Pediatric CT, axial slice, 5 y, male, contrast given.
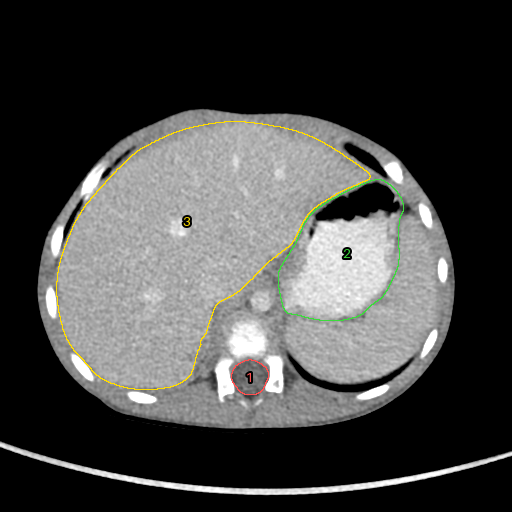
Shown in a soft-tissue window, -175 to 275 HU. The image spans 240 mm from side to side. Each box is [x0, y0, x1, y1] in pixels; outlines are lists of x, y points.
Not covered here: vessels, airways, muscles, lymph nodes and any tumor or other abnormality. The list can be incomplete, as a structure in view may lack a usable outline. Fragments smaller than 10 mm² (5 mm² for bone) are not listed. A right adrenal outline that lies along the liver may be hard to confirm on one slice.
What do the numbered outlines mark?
1: spinal canal
2: stomach
3: liver
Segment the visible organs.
- Spinal canal: [231, 359, 268, 394]
- Left lung: [357, 153, 375, 166]
- Liver: outline 224,121 262,123 302,132 339,151 366,170 370,177 315,207 288,247 239,291 215,306 191,374 185,380 157,389 134,389 110,383 96,375 73,350 60,321 57,272 72,226 90,198 137,150 185,128; about 106.7 cm² on this slice
- Spleen: outline 408,215 417,217 423,224 435,257 438,309 432,328 414,354 378,377 348,382 312,373 289,349 284,337 284,322 289,317 323,322 352,320 387,297 400,263 401,223; about 25.6 cm² on this slice
- Stomach: outline 374,179 390,184 403,203 398,226 398,266 387,290 362,314 348,319 319,320 287,313 280,298 278,271 304,222 328,200; about 28.4 cm² on this slice
- Right adrenal gland: [200, 326, 213, 361]
- Skeleton: [46, 287, 56, 317]; [51, 226, 62, 255]; [71, 354, 93, 380]; [81, 164, 103, 198]; [128, 391, 156, 403]; [215, 358, 234, 401]; [228, 322, 266, 357]; [265, 355, 282, 393]; [357, 385, 388, 399]; [384, 161, 402, 183]; [419, 203, 432, 227]; [421, 330, 437, 357]; [437, 258, 447, 282]
- Outer skin contour: outline 192,108 290,112 325,118 391,152 419,183 439,217 449,245 454,274 453,307 447,333 437,354 423,373 395,398 368,413 328,425 203,431 120,413 84,389 62,365 44,329 37,295 40,258 50,227 84,175 111,146 149,122